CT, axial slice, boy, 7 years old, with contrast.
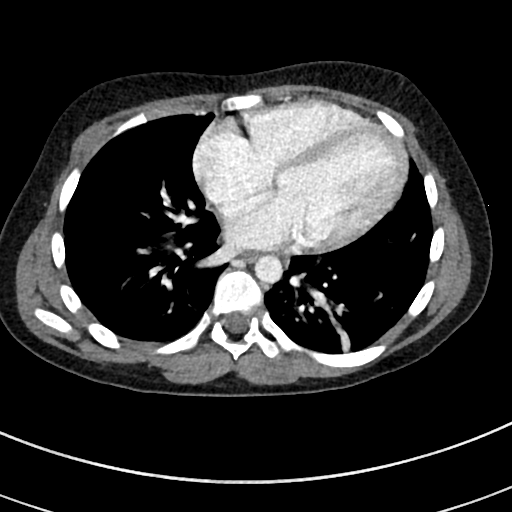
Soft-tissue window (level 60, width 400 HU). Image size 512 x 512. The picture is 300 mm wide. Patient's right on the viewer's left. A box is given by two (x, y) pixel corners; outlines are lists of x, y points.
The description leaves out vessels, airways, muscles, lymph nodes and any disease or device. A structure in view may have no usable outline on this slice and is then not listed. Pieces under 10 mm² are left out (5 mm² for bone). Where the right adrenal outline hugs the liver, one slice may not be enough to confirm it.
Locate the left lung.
Outline (276, 285) (279, 287) (274, 293) (277, 298) (285, 304) (288, 301) (288, 292) (292, 294) (291, 309) (293, 311) (293, 315) (291, 318) (293, 321) (297, 324) (304, 324) (309, 327) (312, 320) (314, 320) (320, 328) (324, 328) (327, 331) (336, 347) (334, 351) (314, 349) (296, 342) (272, 318) (264, 298) (266, 294); outline (412, 167) (423, 181) (431, 221) (423, 282) (392, 325) (371, 342) (354, 349) (350, 334) (340, 319) (350, 314) (350, 309) (343, 301) (337, 301) (326, 293) (329, 285) (326, 281) (321, 283) (322, 288) (313, 285) (306, 279) (306, 270) (291, 271) (290, 265) (296, 257) (310, 260) (314, 268) (323, 267) (331, 273) (333, 281) (337, 280) (338, 274) (325, 262) (366, 241) (396, 210) (404, 196) with a hole (373, 289) (384, 292) (376, 304) (369, 302) (374, 295) (367, 293); (299, 291)-(309, 302).
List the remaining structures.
Vertebral canal: outline (231, 312) (242, 312) (246, 315) (248, 320) (248, 326) (244, 332) (240, 334) (232, 334) (226, 330) (224, 326) (224, 319) (226, 315)
Right lung: outline (208, 115) (211, 120) (197, 138) (191, 154) (191, 173) (203, 198) (203, 209) (212, 214) (219, 231) (215, 238) (216, 248) (196, 259) (192, 255) (186, 267) (193, 273) (205, 272) (214, 276) (211, 299) (201, 311) (196, 305) (186, 303) (197, 320) (176, 337) (137, 339) (117, 333) (94, 314) (70, 279) (64, 242) (68, 205) (87, 166) (115, 138) (163, 118) with a hole (162, 178) (172, 195) (172, 202) (178, 208) (186, 209) (185, 197) (190, 197) (196, 204) (196, 213) (202, 218) (197, 224) (184, 229) (178, 237) (180, 241) (194, 243) (185, 263) (176, 256) (161, 256) (155, 251) (151, 256) (137, 256) (133, 252) (136, 247) (151, 243) (160, 233) (178, 227) (158, 209) (161, 206) (159, 188) with a hole (140, 210) (148, 211) (152, 217) (148, 220) (139, 213) with a hole (158, 261) (167, 261) (170, 266) (182, 264) (173, 279) (174, 290) (180, 300) (167, 316) (161, 314) (166, 310) (170, 296) (164, 288) (157, 287) (157, 277) (141, 289) (137, 288) (147, 279) (147, 268) with a hole (136, 270) (139, 271) (136, 276) (121, 292) (119, 285)
Heart: outline (292, 98) (334, 101) (374, 118) (389, 129) (401, 141) (408, 157) (403, 189) (393, 206) (376, 223) (352, 242) (336, 249) (294, 253) (231, 247) (225, 241) (218, 217) (192, 173) (194, 150) (207, 127) (216, 119)
Esophagus: (240, 250)-(261, 263)
Bone: outline (38, 309) (50, 312) (58, 316) (70, 326) (70, 329) (67, 331) (60, 331) (48, 325) (36, 315) (35, 312); outline (56, 233) (61, 237) (64, 247) (64, 258) (60, 266) (56, 265) (51, 248) (52, 238); outline (75, 170) (79, 174) (77, 183) (67, 203) (63, 209) (61, 209) (59, 200) (62, 187) (68, 177); outline (62, 286) (69, 287) (79, 299) (80, 306) (74, 312) (66, 306) (62, 299) (60, 293) (60, 289); outline (91, 324) (99, 324) (108, 329) (115, 336) (116, 341) (119, 345) (118, 347) (109, 347) (99, 342) (91, 334) (89, 330) (89, 326); outline (141, 114) (145, 117) (146, 120) (144, 122) (127, 127) (117, 133) (118, 129) (123, 124); outline (204, 314) (207, 314) (209, 321) (198, 335) (195, 343) (192, 346) (172, 353) (162, 353) (158, 351) (160, 348) (190, 333) (201, 322); outline (253, 318) (257, 319) (258, 331) (264, 338) (272, 342) (277, 348) (277, 353) (273, 357) (270, 357) (265, 354) (260, 345) (256, 341) (254, 341) (246, 350) (243, 351) (235, 359) (233, 354) (229, 350) (216, 342) (211, 336) (213, 327) (218, 322) (226, 336) (225, 340) (228, 343) (245, 345) (247, 342) (244, 339) (244, 337) (250, 329) (250, 324); outline (234, 272) (244, 272) (252, 278) (259, 288) (260, 300) (258, 303) (252, 305) (245, 311) (237, 309) (216, 314) (213, 310) (218, 283) (223, 277); outline (250, 95) (258, 96) (259, 101) (247, 108) (229, 109) (222, 106) (222, 103) (230, 98); outline (265, 313) (267, 313) (269, 318) (300, 349) (292, 348) (287, 350) (281, 346) (275, 336) (265, 328) (262, 323); outline (377, 346) (383, 346) (384, 348) (376, 357) (363, 364) (349, 367) (330, 366) (318, 361) (312, 355) (313, 353) (327, 355) (352, 353); outline (378, 112) (383, 112) (390, 116) (400, 126) (403, 134) (401, 136) (398, 136) (389, 129) (378, 116); outline (429, 282) (433, 283) (433, 289) (430, 298) (421, 311) (415, 315) (411, 314) (409, 311) (410, 306) (421, 289); outline (428, 175) (431, 175) (433, 178) (437, 192) (437, 200) (433, 206) (428, 201) (424, 184) (424, 179); outline (440, 228) (443, 230) (443, 249) (439, 257) (433, 261) (430, 258) (430, 247) (435, 232)
Body surface (skin): outline (319, 60) (370, 64) (393, 70) (410, 80) (446, 124) (479, 188) (491, 233) (489, 280) (476, 310) (441, 344) (409, 365) (342, 389) (257, 397) (200, 397) (133, 391) (80, 377) (38, 357) (1, 325) (1, 223) (32, 171) (56, 121) (79, 95) (101, 82) (129, 74) (156, 71) (243, 74)